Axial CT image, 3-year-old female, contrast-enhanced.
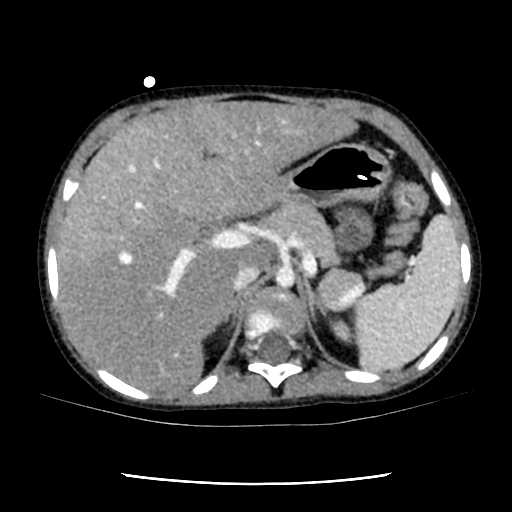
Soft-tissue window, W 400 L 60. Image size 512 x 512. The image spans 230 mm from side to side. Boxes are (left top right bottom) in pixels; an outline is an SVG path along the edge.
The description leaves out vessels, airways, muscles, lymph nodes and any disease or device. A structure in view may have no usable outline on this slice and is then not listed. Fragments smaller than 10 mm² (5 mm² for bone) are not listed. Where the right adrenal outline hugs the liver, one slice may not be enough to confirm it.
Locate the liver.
Outline M208 102L322 107L349 118L358 124L359 129L286 165L279 172L280 198L273 207L238 218L210 236L209 243L214 249L270 243L275 248L276 258L266 266L251 264L235 272L232 299L219 324L201 340L203 365L197 381L182 392L151 393L93 366L72 343L59 310V235L85 169L120 127L152 112Z.
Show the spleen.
Outline M438 213L449 217L459 255L460 275L451 312L435 339L416 357L395 369L365 370L359 360L353 307L370 291L387 283L405 284L411 278L424 230Z.
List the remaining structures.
Spinal canal: outline M271 332L281 333L286 339L289 346V354L287 358L276 365H273L265 361L261 357L262 342L265 336Z
Stomach: outline M346 142L373 148L391 165L394 177L381 196L368 202L349 199L328 208L317 207L304 200H281L280 177L285 172L331 146Z
Pancreas: outline M294 201L310 204L325 220L339 254V261L336 264L321 267L311 245L299 235L292 234L282 237L276 229L260 228L258 226L260 220L275 207Z; outline M333 269H343L354 272L359 274L361 276V279L357 283L350 285L335 301L324 305L318 298L316 288L324 275Z
Small intestine: outline M347 202H355L364 205L370 212L376 225V236L372 245L361 252L350 255H344L340 251L333 233V229L338 222L332 212L334 209Z
Large intestine: outline M400 176L414 180L428 190V206L420 217L419 233L406 247V261L403 270L398 275L388 279L369 281L364 277L363 270L367 267L377 266L382 260L384 233L396 218L390 193L394 181Z
Right adrenal gland: (224 296 240 328)
Left adrenal gland: (303 276 326 323)
Left kidney: outline M330 316H340L346 321L353 333L354 343L352 345L345 346L335 338L327 320Z
Skeleton: (47 249 58 297); (63 179 78 200); outline M99 370L106 371L124 383L143 392L147 395V397L135 398L115 390L100 377L98 373Z; (193 375 217 394); (248 314 275 336); outline M255 362L267 363L271 366H276L282 363H291L299 366L301 369L298 372L285 377L275 387L263 375L252 371L248 368L250 364Z; (345 371 378 382); (418 336 447 369); (431 172 450 205); (460 244 470 282)
Outer skin contour: outline M210 84L334 88L367 94L406 116L439 155L459 186L471 213L479 243L481 279L475 314L463 342L449 362L425 384L405 395L374 403L327 404L284 410L155 412L127 407L105 398L85 382L65 359L46 321L37 267L42 213L60 167L85 129L118 102L157 88Z